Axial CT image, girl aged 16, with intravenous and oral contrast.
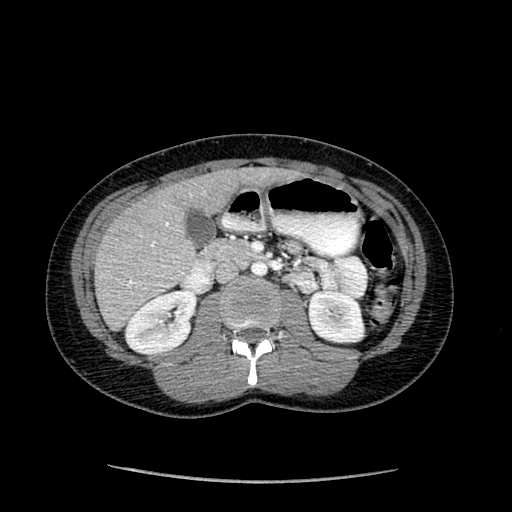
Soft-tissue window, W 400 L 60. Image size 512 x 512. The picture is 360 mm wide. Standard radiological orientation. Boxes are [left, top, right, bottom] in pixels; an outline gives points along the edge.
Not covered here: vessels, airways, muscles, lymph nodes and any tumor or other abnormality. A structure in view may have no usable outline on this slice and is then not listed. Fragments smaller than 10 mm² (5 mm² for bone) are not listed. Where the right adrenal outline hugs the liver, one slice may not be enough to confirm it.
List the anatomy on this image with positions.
Liver: outline 250,167 281,168 301,174 270,185 240,184 214,214 196,204 189,204 183,211 182,229 194,255 186,273 176,285 142,302 121,329 109,329 100,311 94,281 98,246 109,223 129,206 166,186 215,171
Gallbladder: outline 191,207 195,207 204,211 212,219 215,225 215,235 213,239 203,247 197,247 194,245 187,236 184,228 184,214 186,210
Stomach: outline 298,177 317,178 355,197 361,221 358,242 350,252 327,258 296,239 272,230 236,234 219,226 219,215 240,189 265,190
Duodenum: outline 221,238 243,240 247,242 254,256 250,265 247,268 242,269 236,263 232,255 227,254 217,263 214,270 213,285 209,290 199,293 182,287 181,282 190,269 197,254 214,241
Small bowel: outline 286,239 299,243 308,254 324,260 337,260 351,255 357,257 367,272 367,282 362,295 355,297 334,288 319,288 305,294 295,285 283,282 281,277 300,264 298,258 281,245 281,242
Large bowel: outline 365,210 377,215 386,225 393,238 400,265 399,290 394,309 389,319 377,328 372,325 370,319 373,295 372,276 360,251
Right kidney: outline 179,290 190,291 194,293 196,298 195,308 189,317 189,332 186,338 176,347 161,353 140,354 132,350 125,337 125,329 132,316 151,300
Left kidney: outline 319,291 339,292 353,298 357,302 364,329 364,334 360,340 338,342 323,338 314,331 309,319 309,303 312,295
Bone: outline 235,340 246,343 253,355 261,341 268,340 271,344 271,349 269,351 257,357 254,357 257,380 253,385 251,385 248,382 248,376 250,372 250,360 244,355 233,350 232,343
Body surface (skin): outline 226,134 285,134 344,148 392,173 427,209 449,256 453,310 439,353 404,390 381,403 351,411 317,413 250,403 217,415 186,419 151,413 117,401 88,384 65,361 48,326 46,274 54,241 68,214 96,183 117,168 158,150